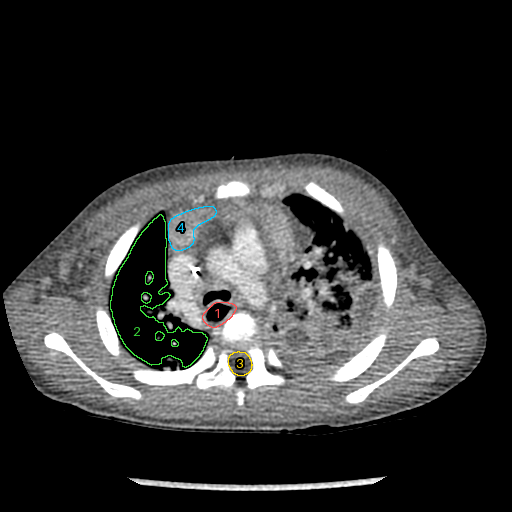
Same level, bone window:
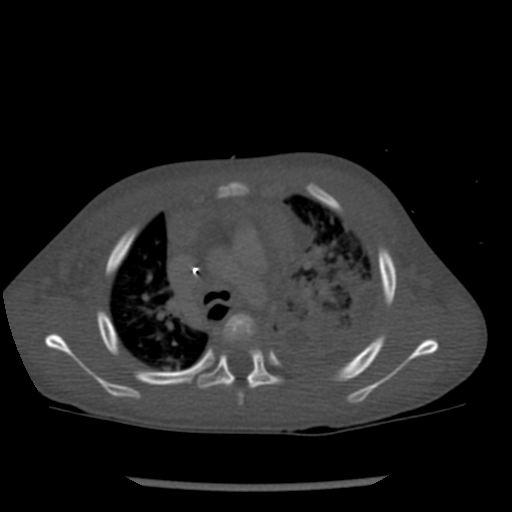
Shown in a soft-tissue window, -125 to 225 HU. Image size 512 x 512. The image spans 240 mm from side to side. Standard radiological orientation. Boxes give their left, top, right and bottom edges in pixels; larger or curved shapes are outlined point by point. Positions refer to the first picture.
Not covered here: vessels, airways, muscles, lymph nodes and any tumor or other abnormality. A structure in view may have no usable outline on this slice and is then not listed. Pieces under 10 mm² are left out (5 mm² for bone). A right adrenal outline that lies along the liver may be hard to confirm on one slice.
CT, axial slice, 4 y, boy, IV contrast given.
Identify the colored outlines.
1: esophagus
2: right lung
3: spinal canal
4: thymus
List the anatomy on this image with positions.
Spinal canal: left=228, top=351, right=252, bottom=375
Right lung: outline (159, 214) (165, 221) (167, 284) (158, 292) (170, 295) (152, 309) (144, 305) (140, 309) (147, 316) (163, 322) (168, 332) (178, 326) (182, 331) (187, 328) (205, 334) (207, 340) (203, 350) (186, 367) (170, 355) (163, 357) (161, 363) (151, 365) (134, 355) (120, 338) (110, 309) (112, 287) (120, 267) (141, 232)
Left lung: outline (293, 193) (307, 196) (327, 207) (358, 236) (371, 262) (369, 279) (362, 279) (357, 273) (349, 270) (340, 270) (330, 279) (327, 277) (327, 269) (322, 259) (323, 249) (320, 246) (308, 249) (314, 235) (284, 201)
Thymus: outline (203, 206) (213, 206) (216, 210) (215, 215) (199, 224) (193, 230) (194, 240) (189, 247) (182, 250) (173, 249) (168, 240) (168, 223) (170, 219) (185, 211)
Esophagus: left=202, top=302, right=236, bottom=327
Bones: outline (51, 333) (56, 333) (60, 335) (72, 352) (86, 367) (97, 376) (113, 384) (119, 384) (133, 388) (139, 392) (140, 397) (135, 398) (128, 396) (113, 396) (110, 394) (71, 356) (63, 351) (50, 348) (45, 344) (44, 338); outline (99, 310) (105, 312) (115, 331) (118, 346) (117, 355) (114, 355) (107, 349) (101, 338) (97, 325) (97, 312); outline (133, 227) (136, 227) (137, 231) (125, 255) (117, 267) (109, 275) (107, 275) (105, 269) (111, 251) (118, 240) (128, 230); outline (209, 348) (213, 351) (214, 360) (210, 366) (202, 370) (200, 373) (202, 374) (213, 371) (218, 364) (220, 355) (224, 353) (227, 357) (229, 370) (234, 376) (234, 380) (230, 386) (212, 385) (206, 388) (200, 388) (197, 385) (198, 373) (193, 377) (190, 383) (184, 382) (170, 385) (153, 385) (140, 381) (135, 377) (134, 373) (138, 370) (186, 370) (197, 363); left=217, top=181, right=248, bottom=197; left=222, top=313, right=254, bottom=340; left=236, top=390, right=243, bottom=404; outline (253, 348) (258, 348) (263, 354) (264, 367) (266, 371) (272, 375) (280, 377) (283, 380) (282, 382) (278, 384) (260, 385) (254, 388) (248, 386) (246, 377) (253, 369) (253, 362) (249, 350); left=268, top=350, right=280, bottom=365; left=306, top=183, right=342, bottom=211; outline (382, 334) (385, 336) (384, 344) (368, 367) (355, 377) (345, 381) (333, 379) (339, 369) (374, 339); outline (428, 338) (433, 338) (438, 343) (438, 348) (433, 353) (418, 356) (411, 359) (389, 379) (374, 388) (363, 400) (358, 402) (350, 402) (346, 399) (346, 397) (352, 392) (385, 377) (405, 360) (423, 340); left=378, top=247, right=396, bottom=306
Skin surface: outline (286, 153) (319, 153) (342, 158) (371, 173) (392, 193) (426, 243) (471, 296) (482, 316) (485, 346) (477, 365) (467, 377) (425, 405) (366, 425) (320, 427) (288, 433) (211, 433) (133, 425) (88, 414) (49, 397) (37, 386) (14, 339) (3, 296) (15, 277) (94, 198) (125, 178) (167, 164)